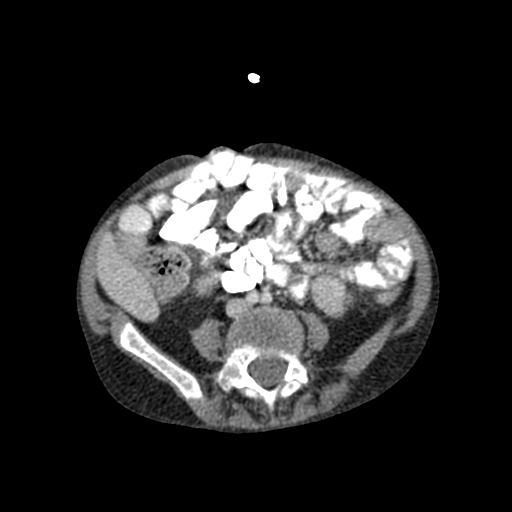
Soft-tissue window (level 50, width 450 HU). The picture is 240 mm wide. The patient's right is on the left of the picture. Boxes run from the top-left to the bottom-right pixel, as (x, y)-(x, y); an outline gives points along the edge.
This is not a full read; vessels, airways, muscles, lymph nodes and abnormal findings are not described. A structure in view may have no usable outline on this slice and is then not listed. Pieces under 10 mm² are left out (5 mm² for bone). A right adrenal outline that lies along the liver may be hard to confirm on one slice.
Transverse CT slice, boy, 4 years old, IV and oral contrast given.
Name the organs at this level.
Liver, small intestine, large intestine, right kidney and left kidney.
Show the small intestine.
Outline (216, 148) (228, 148) (245, 156) (276, 157) (307, 164) (369, 192) (388, 210) (409, 241) (414, 262) (407, 280) (389, 288) (371, 288) (348, 283) (339, 275) (322, 270) (311, 277) (303, 306) (294, 303) (290, 293) (270, 279) (247, 292) (228, 292) (220, 286) (215, 290) (213, 275) (200, 270) (199, 255) (195, 250) (154, 243) (164, 241) (158, 231) (172, 213) (170, 211) (154, 223) (146, 236) (148, 244) (131, 262) (115, 246) (114, 234) (118, 229) (121, 208) (131, 202) (144, 203) (153, 195) (175, 186) with a hole (219, 184) (226, 188) (239, 184) (248, 187) (224, 218) (234, 233) (263, 213) (274, 218) (271, 231) (246, 242) (223, 238) (217, 228) (210, 225) (219, 199) (216, 196) (203, 197) with a hole (352, 209) (357, 211) (349, 218) (331, 222) (318, 230) (315, 246) (321, 253) (328, 254) (343, 247) (355, 248) (364, 242) (376, 242) (381, 245) (376, 258) (373, 261) (308, 262) (299, 242) (314, 221) (326, 211) (337, 216).
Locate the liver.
Outline (106, 230) (113, 235) (114, 249) (138, 270) (150, 284) (159, 309) (159, 314) (153, 321) (145, 322) (137, 318) (118, 304) (101, 284) (96, 269) (96, 256) (99, 241).
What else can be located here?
- Large intestine: (134, 244)-(192, 305); (372, 286)-(403, 306)
- Right kidney: (192, 275)-(212, 296)
- Left kidney: (311, 273)-(345, 317)
- Bones: outline (128, 323) (157, 353) (194, 378) (201, 392) (200, 397) (186, 397) (178, 386) (154, 365) (122, 346) (120, 343) (120, 334); outline (245, 346) (250, 346) (258, 352) (258, 355) (247, 365) (246, 371) (248, 375) (264, 390) (269, 392) (276, 389) (277, 390) (271, 405) (258, 392) (256, 395) (252, 396) (246, 393) (246, 387) (239, 388) (231, 386) (228, 389) (225, 389) (219, 381) (220, 372) (227, 363) (228, 358) (234, 350); outline (281, 352) (284, 354) (295, 356) (299, 363) (305, 369) (305, 375) (307, 379) (304, 383) (302, 382) (294, 391) (285, 396) (281, 394) (281, 391) (287, 383) (284, 377) (287, 371) (289, 361) (280, 354)
- Skin surface: outline (262, 143) (284, 144) (332, 160) (376, 184) (414, 219) (431, 247) (439, 280) (437, 309) (427, 340) (412, 366) (388, 389) (347, 411) (311, 423) (262, 432) (230, 433) (165, 423) (140, 415) (118, 402) (106, 389) (94, 367) (80, 325) (76, 287) (80, 261) (90, 234) (116, 197) (157, 164) (216, 148)